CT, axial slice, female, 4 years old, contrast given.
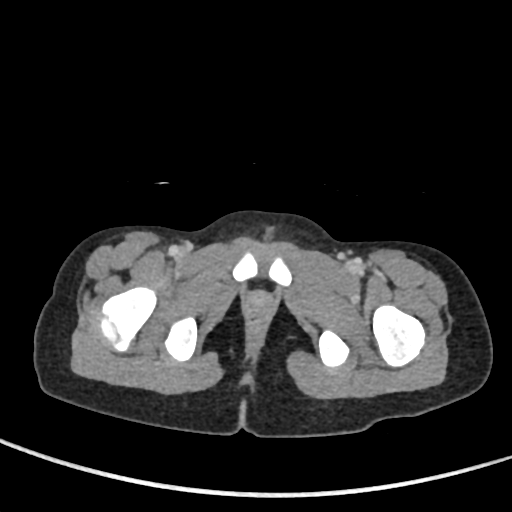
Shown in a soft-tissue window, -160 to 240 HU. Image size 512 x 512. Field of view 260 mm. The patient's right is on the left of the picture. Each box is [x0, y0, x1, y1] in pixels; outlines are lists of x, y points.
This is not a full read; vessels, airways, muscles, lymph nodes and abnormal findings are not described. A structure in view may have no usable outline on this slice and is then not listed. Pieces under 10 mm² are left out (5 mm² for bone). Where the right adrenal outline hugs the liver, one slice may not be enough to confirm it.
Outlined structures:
The rectum is at [249, 312, 265, 325]. Right proximal femur at [100, 287, 156, 351]. Left proximal femur at [373, 306, 424, 365]. Other bones at [165, 317, 196, 360]; [233, 253, 257, 280]; [269, 258, 291, 285]; [319, 331, 348, 366]. Skin surface at outline 244,210 302,216 343,240 414,242 448,256 473,286 489,327 492,362 483,384 471,395 429,413 389,420 353,434 292,441 270,441 245,434 201,435 151,427 70,405 43,390 34,367 36,324 61,265 81,241 96,232 117,226 156,225 191,230.